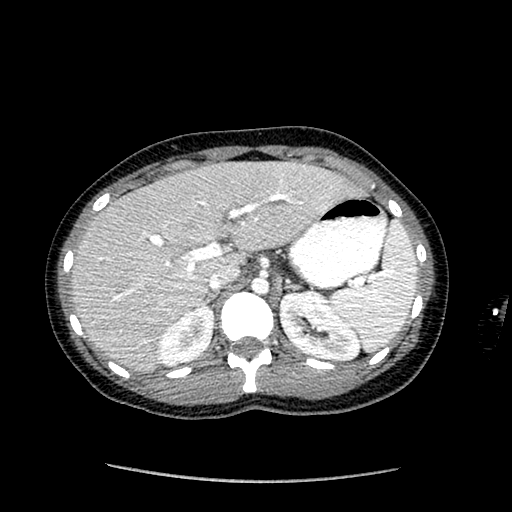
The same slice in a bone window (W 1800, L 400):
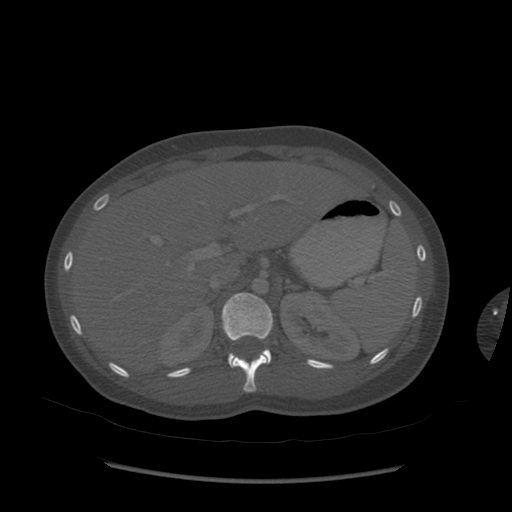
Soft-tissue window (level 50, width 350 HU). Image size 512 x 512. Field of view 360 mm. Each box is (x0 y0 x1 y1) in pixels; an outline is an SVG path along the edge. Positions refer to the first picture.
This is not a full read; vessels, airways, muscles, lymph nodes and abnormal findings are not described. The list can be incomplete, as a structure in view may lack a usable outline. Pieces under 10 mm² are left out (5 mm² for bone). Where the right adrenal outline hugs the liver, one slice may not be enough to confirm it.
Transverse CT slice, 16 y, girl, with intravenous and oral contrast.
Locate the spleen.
Outline M393 219L403 225L416 261L413 300L393 338L383 347L365 352L359 333L336 312L330 297L342 289L365 287L376 279L382 269L384 245Z.
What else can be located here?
- Spinal canal: (235 337 261 357)
- Liver: outline M254 161L325 168L349 179L366 195H349L335 201L288 242L250 250L242 264H221L209 278L206 295L177 317L155 340L154 353L158 363L155 370L137 372L108 357L84 330L72 296L74 261L91 222L119 198L164 178L211 164Z
- Stomach: outline M349 198L371 200L387 216L379 260L370 270L335 288L316 289L294 271L288 250L324 212Z
- Right kidney: (157 305 214 367)
- Left kidney: outline M305 291H314L321 295L332 310L353 330L360 345L356 356L344 361L322 359L301 351L291 342L280 322V301L286 294Z
- Skeleton: (63 251 73 271); (70 314 82 335); (93 193 109 210); (108 361 129 378); (167 367 190 378); (221 292 273 341); outline M266 348L270 351L272 358L271 361L267 364H262L256 370L255 391L246 392L242 389L245 382V373L240 367H231L229 365L227 362L228 354L231 352L234 355L244 358L246 361L250 362L262 350Z; (306 358 333 370); (369 347 388 364); (388 200 401 216); (410 296 422 317); (415 244 426 262)
- Outer skin contour: outline M273 126H309L348 138L398 178L432 217L445 249L449 286L441 331L427 361L408 384L392 395L365 407L325 415H288L256 409L215 419H178L125 405L101 394L68 359L54 335L48 316L44 276L50 246L62 218L99 177L151 144L194 132Z; (478 296 505 349)